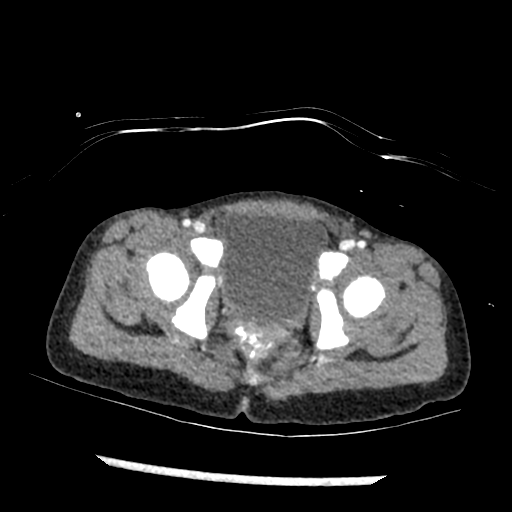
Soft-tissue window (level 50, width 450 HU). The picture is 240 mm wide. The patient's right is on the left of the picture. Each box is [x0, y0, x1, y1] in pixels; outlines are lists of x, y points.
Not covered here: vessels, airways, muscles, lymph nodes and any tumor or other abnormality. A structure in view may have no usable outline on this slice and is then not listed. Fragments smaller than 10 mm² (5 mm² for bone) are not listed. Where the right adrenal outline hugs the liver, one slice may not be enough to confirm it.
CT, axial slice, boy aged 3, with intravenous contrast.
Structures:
| Label | Position |
|---|---|
| Urinary bladder | outline 225,213 286,220 314,219 324,227 328,242 317,262 305,322 300,328 261,326 226,317 219,270 224,246 215,228 216,218 |
| Rectum | [226, 321, 290, 363] |
| Right femoral head | [146, 252, 187, 300] |
| Left femoral head | [343, 274, 384, 317] |
| Other bones | outline 203,275 213,276 215,279 215,285 211,293 204,300 203,324 205,333 199,337 196,335 187,334 177,328 171,320 175,315 176,309 189,297 197,279; [190, 237, 221, 267]; [317, 288, 348, 349]; [318, 252, 348, 280] |
| Skin surface | outline 247,191 279,191 328,202 430,255 450,279 465,321 470,367 461,390 445,401 412,413 373,422 328,427 263,425 241,419 208,417 133,399 81,383 55,368 46,345 48,325 74,257 92,230 125,211 173,208 |